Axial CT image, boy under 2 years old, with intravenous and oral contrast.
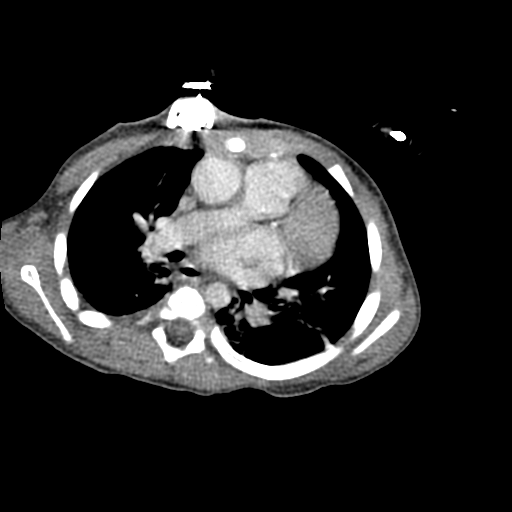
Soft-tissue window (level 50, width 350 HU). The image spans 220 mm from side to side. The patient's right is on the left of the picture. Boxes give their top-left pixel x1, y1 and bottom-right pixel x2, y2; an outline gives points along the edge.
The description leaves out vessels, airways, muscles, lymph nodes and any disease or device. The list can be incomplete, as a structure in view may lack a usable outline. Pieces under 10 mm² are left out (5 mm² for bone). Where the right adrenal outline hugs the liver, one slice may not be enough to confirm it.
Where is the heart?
Outline [218, 154, 288, 158, 317, 183, 330, 198, 336, 216, 335, 236, 327, 256, 310, 269, 279, 275, 259, 288, 233, 285, 200, 264, 180, 242, 176, 228, 177, 210, 197, 162]; about 30.9 cm² on this slice.
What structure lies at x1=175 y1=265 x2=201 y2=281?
Esophagus.
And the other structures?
- Right lung: outline [157, 147, 198, 149, 202, 152, 170, 214, 145, 217, 136, 212, 132, 215, 134, 225, 143, 236, 138, 248, 140, 257, 147, 267, 155, 265, 167, 271, 166, 275, 155, 280, 167, 290, 156, 302, 143, 309, 121, 315, 105, 313, 84, 297, 70, 273, 70, 225, 79, 205, 104, 174, 124, 161]; about 24.3 cm² on this slice
- Spinal canal: x1=167 y1=318 x2=192 y2=343
- Left lung: outline [300, 156, 307, 156, 320, 164, 357, 209, 367, 239, 369, 281, 353, 321, 335, 341, 325, 338, 319, 351, 305, 357, 284, 363, 261, 363, 235, 349, 216, 314, 226, 309, 235, 326, 243, 322, 252, 328, 271, 324, 281, 308, 302, 293, 287, 285, 288, 279, 323, 265, 334, 254, 340, 234, 341, 220, 336, 201, 330, 191, 300, 163]; x1=255 y1=288 x2=277 y2=302; about 20.1 cm² on this slice
- Skeleton: outline [25, 265, 32, 265, 36, 269, 41, 290, 54, 313, 66, 329, 70, 337, 68, 340, 64, 338, 60, 328, 51, 316, 39, 293, 33, 286, 22, 279, 20, 272, 22, 267]; x1=54 y1=234 x2=66 y2=273; x1=60 y1=278 x2=77 y2=309; outline [94, 172, 96, 172, 97, 174, 92, 184, 78, 204, 72, 210, 70, 210, 70, 204, 74, 195, 81, 185]; x1=79 y1=311 x2=109 y2=327; outline [158, 327, 160, 327, 164, 333, 165, 342, 170, 347, 181, 351, 186, 348, 187, 345, 194, 338, 196, 331, 200, 329, 204, 334, 203, 349, 199, 352, 187, 353, 173, 361, 168, 361, 165, 359, 164, 352, 152, 334, 152, 332]; x1=160 y1=286 x2=204 y2=319; outline [215, 327, 218, 328, 226, 342, 235, 352, 253, 362, 267, 366, 286, 365, 322, 354, 328, 349, 328, 345, 338, 348, 339, 351, 324, 364, 304, 374, 286, 379, 266, 379, 239, 369, 221, 355, 211, 338, 212, 330]; x1=230 y1=138 x2=243 y2=150; x1=329 y1=165 x2=352 y2=194; outline [374, 292, 379, 293, 379, 302, 375, 313, 365, 328, 359, 334, 354, 336, 354, 324, 360, 308, 366, 298]; outline [395, 310, 397, 310, 399, 313, 396, 321, 385, 332, 365, 348, 355, 353, 355, 349, 375, 330, 389, 314]; x1=368 y1=222 x2=382 y2=270
- Outer skin contour: outline [190, 99, 208, 100, 230, 116, 265, 119, 310, 132, 337, 147, 374, 182, 393, 219, 419, 297, 417, 328, 407, 345, 388, 363, 354, 381, 326, 385, 300, 395, 279, 397, 249, 385, 197, 393, 107, 373, 86, 365, 58, 350, 8, 310, 0, 270, 0, 241, 5, 221, 35, 204, 63, 164, 77, 150, 113, 126, 155, 116, 174, 102]